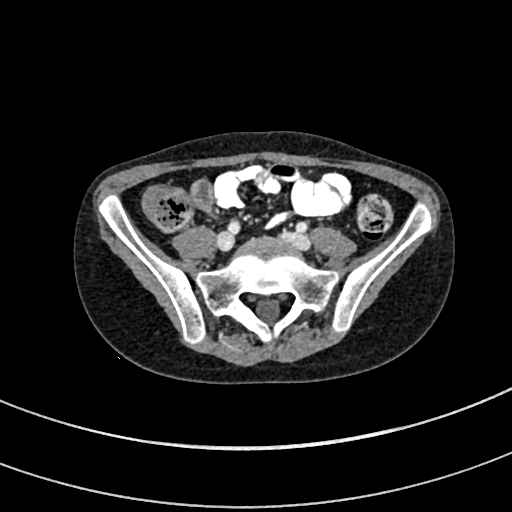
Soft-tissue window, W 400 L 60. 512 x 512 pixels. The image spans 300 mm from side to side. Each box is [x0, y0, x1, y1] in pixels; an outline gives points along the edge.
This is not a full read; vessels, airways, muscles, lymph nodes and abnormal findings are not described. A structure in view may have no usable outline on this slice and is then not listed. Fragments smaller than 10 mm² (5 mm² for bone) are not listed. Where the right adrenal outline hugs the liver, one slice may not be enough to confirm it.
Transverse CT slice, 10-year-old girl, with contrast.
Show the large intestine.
Outline 158,184 167,184 182,188 191,198 194,208 193,215 190,222 183,229 175,232 162,231 144,213 142,209 142,195 147,188; outline 370,193 377,193 383,196 390,204 393,212 393,221 390,227 383,234 383,236 376,241 368,240 361,234 356,220 356,207 359,200 363,196.
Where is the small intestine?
Outline 275,163 291,164 298,168 305,179 313,182 328,172 344,175 351,184 350,204 330,216 302,216 295,213 283,223 266,229 267,222 275,214 293,209 290,197 293,183 281,180 279,193 265,194 249,179 240,183 236,189 244,204 243,208 231,206 224,209 214,205 212,210 217,216 215,218 196,209 190,193 193,182 202,178 213,182 220,173 227,170 239,171 255,164 267,168.
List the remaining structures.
Skeleton: outline 109,196 114,196 119,201 127,220 141,242 156,257 180,270 187,279 203,322 204,334 200,340 190,342 184,337 180,318 166,289 112,229 101,213 100,205; outline 241,256 255,256 263,261 292,256 316,270 334,272 337,279 320,309 304,308 277,334 274,333 274,327 289,312 295,296 289,291 242,292 239,300 271,335 265,341 234,317 213,313 197,281 200,273 222,270; outline 419,204 423,205 429,213 431,222 428,230 407,245 371,280 353,313 348,327 341,331 336,330 333,326 336,305 349,275 381,253 398,236
Outer skin contour: outline 268,130 292,130 338,140 410,166 437,183 451,211 455,237 453,274 437,318 398,357 361,373 325,381 218,385 174,379 139,367 111,347 98,332 78,292 72,250 76,221 86,191 105,170 127,160 214,134